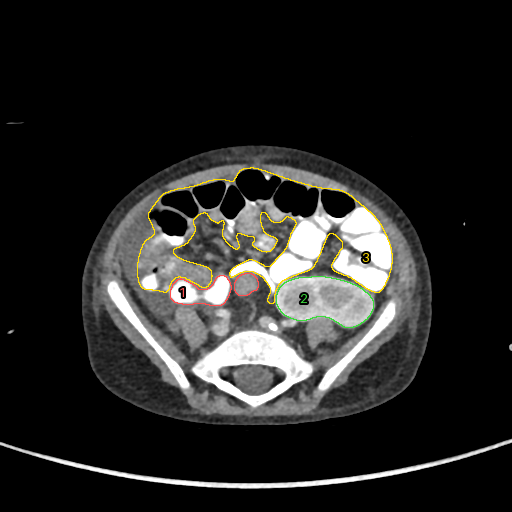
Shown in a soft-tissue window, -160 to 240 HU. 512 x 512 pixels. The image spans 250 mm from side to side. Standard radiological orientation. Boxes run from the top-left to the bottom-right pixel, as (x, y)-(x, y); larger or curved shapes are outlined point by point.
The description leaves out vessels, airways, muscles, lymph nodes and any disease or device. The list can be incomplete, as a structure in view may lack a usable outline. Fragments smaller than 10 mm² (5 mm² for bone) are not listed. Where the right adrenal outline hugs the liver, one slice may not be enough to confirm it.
CT, axial slice, male, 2 years old, contrast given.
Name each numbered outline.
1: large intestine
2: left kidney
3: small intestine
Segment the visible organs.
- Small intestine: outline (250, 167) (312, 186) (342, 190) (370, 211) (381, 224) (391, 247) (391, 269) (383, 288) (379, 292) (371, 291) (332, 269) (331, 264) (342, 242) (330, 233) (314, 266) (283, 280) (275, 291) (274, 302) (269, 303) (270, 288) (261, 276) (252, 271) (229, 275) (233, 267) (248, 259) (269, 266) (286, 247) (295, 221) (287, 216) (280, 222) (273, 222) (264, 212) (260, 215) (263, 230) (277, 239) (270, 251) (257, 249) (252, 245) (252, 236) (240, 233) (236, 236) (239, 247) (233, 248) (222, 236) (223, 221) (217, 223) (204, 212) (193, 220) (195, 231) (188, 242) (173, 252) (184, 260) (208, 267) (212, 275) (208, 286) (201, 287) (179, 276) (166, 292) (142, 288) (137, 277) (138, 256) (144, 241) (154, 233) (148, 212) (158, 198) (170, 190) (208, 180) (232, 181) (239, 170)
- Large intestine: (170, 275)-(231, 305); (234, 273)-(258, 295)
- Left kidney: outline (311, 276) (336, 278) (359, 286) (373, 300) (370, 315) (353, 327) (344, 327) (324, 316) (296, 320) (284, 315) (276, 304) (279, 287) (288, 280)
- Bones: outline (111, 282) (116, 283) (132, 311) (147, 332) (179, 366) (187, 381) (187, 387) (182, 387) (180, 385) (167, 364) (116, 305) (108, 292) (108, 285); outline (246, 331) (257, 331) (277, 337) (308, 364) (311, 371) (303, 379) (255, 406) (220, 389) (195, 373) (193, 368) (207, 355) (234, 335) with a hole (239, 363) (275, 365) (284, 370) (287, 376) (267, 393) (249, 396) (221, 380) (217, 375) (219, 367); outline (391, 302) (394, 304) (394, 314) (391, 320) (355, 354) (326, 388) (320, 389) (319, 386) (328, 370) (342, 359) (364, 337) (373, 327) (388, 304)
- Skin surface: outline (230, 146) (284, 146) (342, 164) (390, 196) (413, 225) (429, 268) (431, 321) (419, 366) (408, 385) (394, 397) (360, 413) (310, 423) (212, 425) (172, 419) (137, 407) (109, 390) (94, 372) (82, 324) (82, 275) (92, 243) (104, 221) (131, 190) (157, 172) (191, 156)